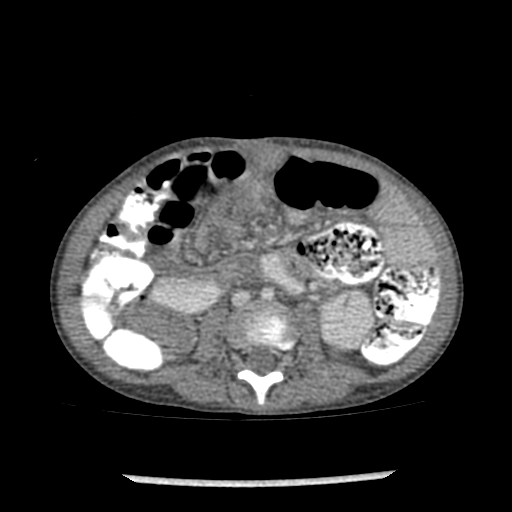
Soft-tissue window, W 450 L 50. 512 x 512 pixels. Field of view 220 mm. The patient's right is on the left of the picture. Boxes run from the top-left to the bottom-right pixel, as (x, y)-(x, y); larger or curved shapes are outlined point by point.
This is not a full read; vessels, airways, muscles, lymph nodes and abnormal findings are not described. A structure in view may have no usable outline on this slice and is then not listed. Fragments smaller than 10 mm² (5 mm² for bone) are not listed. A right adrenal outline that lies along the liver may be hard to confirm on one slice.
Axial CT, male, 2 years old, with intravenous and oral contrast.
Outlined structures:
The small bowel is at outline (272, 146) (287, 151) (286, 156) (272, 166) (268, 180) (271, 197) (281, 208) (299, 214) (318, 210) (341, 216) (362, 214) (379, 199) (383, 187) (381, 181) (386, 179) (396, 185) (413, 206) (435, 246) (436, 258) (427, 263) (387, 264) (387, 247) (379, 231) (369, 223) (353, 218) (337, 219) (318, 230) (302, 232) (295, 237) (290, 249) (305, 266) (324, 280) (346, 287) (363, 287) (369, 293) (373, 324) (358, 347) (339, 349) (322, 339) (318, 312) (309, 297) (289, 299) (275, 287) (246, 285) (236, 288) (223, 303) (210, 307) (204, 313) (197, 327) (193, 349) (183, 361) (167, 362) (164, 349) (152, 336) (125, 327) (118, 321) (123, 311) (156, 277) (145, 257) (148, 246) (146, 230) (158, 216) (164, 202) (173, 196) (171, 186) (182, 167) (205, 164) (215, 151) (221, 149). Large bowel at outline (195, 150) (210, 151) (212, 155) (205, 162) (184, 164) (176, 172) (169, 187) (170, 197) (161, 204) (144, 231) (146, 246) (143, 257) (154, 276) (117, 318) (122, 327) (156, 342) (163, 352) (163, 361) (157, 369) (150, 371) (126, 369) (108, 358) (84, 323) (79, 303) (84, 263) (113, 210) (133, 185) (158, 162); outline (291, 154) (322, 157) (366, 170) (379, 180) (379, 195) (368, 208) (353, 214) (323, 208) (297, 211) (283, 207) (273, 196) (270, 180) (274, 167); outline (342, 220) (361, 222) (379, 234) (385, 249) (384, 269) (392, 265) (431, 264) (441, 275) (439, 297) (428, 330) (413, 350) (395, 365) (379, 368) (362, 357) (362, 345) (375, 324) (371, 295) (374, 281) (347, 285) (323, 277) (293, 250) (295, 241) (304, 234) (319, 232). The left kidney is at (328, 347)-(339, 358). The bone is at outline (247, 369) (261, 377) (271, 372) (279, 371) (283, 377) (280, 381) (272, 383) (267, 388) (264, 394) (263, 403) (258, 402) (257, 393) (252, 385) (245, 379) (241, 379) (238, 377) (239, 372); outline (273, 316) (276, 317) (285, 326) (282, 329) (280, 335) (281, 337) (279, 340) (282, 343) (291, 342) (292, 343) (290, 347) (283, 349) (275, 344) (260, 341) (261, 336) (263, 336) (264, 333) (257, 330) (258, 328) (263, 327) (265, 325) (264, 322). Body surface (skin): outline (268, 136) (319, 140) (350, 148) (395, 170) (427, 197) (451, 233) (461, 266) (463, 301) (449, 344) (420, 377) (388, 397) (357, 407) (293, 417) (202, 413) (162, 407) (137, 401) (103, 385) (85, 371) (64, 346) (50, 305) (54, 258) (71, 222) (113, 178) (165, 148) (190, 140) (246, 140).